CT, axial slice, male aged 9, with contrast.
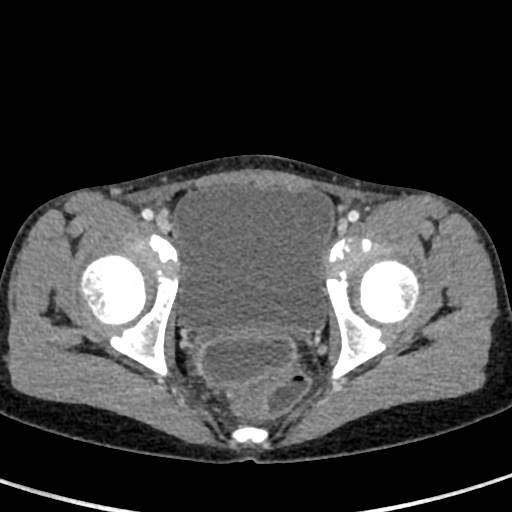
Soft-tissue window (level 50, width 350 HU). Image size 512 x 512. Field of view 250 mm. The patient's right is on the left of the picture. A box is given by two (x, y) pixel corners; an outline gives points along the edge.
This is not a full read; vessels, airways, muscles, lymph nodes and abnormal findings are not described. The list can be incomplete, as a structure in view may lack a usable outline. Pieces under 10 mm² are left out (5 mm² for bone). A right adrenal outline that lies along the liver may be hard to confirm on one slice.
Anatomy:
The right femoral head is at outline (106, 255) (119, 255) (127, 258) (140, 272) (145, 287) (143, 309) (136, 317) (123, 324) (108, 324) (100, 321) (89, 308) (82, 293) (81, 282) (85, 269) (92, 261). The urinary bladder is at outline (226, 186) (310, 188) (330, 198) (333, 221) (321, 262) (326, 316) (318, 329) (306, 332) (245, 327) (199, 331) (184, 325) (180, 301) (181, 251) (175, 232) (174, 211) (192, 190). The large intestine is at outline (254, 329) (269, 329) (289, 334) (297, 350) (295, 363) (247, 387) (222, 390) (206, 383) (196, 367) (196, 355) (201, 345) (207, 339) (220, 334). Rectum: outline (295, 368) (308, 374) (311, 384) (303, 399) (284, 415) (270, 420) (247, 421) (233, 413) (231, 404) (243, 394) (259, 384). Left femoral head at outline (385, 260) (406, 265) (415, 275) (418, 285) (418, 296) (411, 313) (402, 321) (394, 323) (380, 322) (371, 318) (364, 311) (360, 300) (360, 289) (364, 275) (372, 266). The other bones are at outline (160, 276) (177, 281) (177, 289) (164, 330) (163, 355) (166, 368) (164, 374) (158, 373) (122, 353) (111, 344) (111, 339) (114, 336) (121, 337) (125, 330) (135, 326) (151, 311) (156, 302) (158, 287) (161, 283) (158, 279); outline (153, 235) (159, 236) (171, 245) (176, 252) (177, 258) (175, 261) (172, 259) (168, 259) (163, 262) (160, 259) (158, 252) (155, 251) (149, 243); (234, 428)-(266, 442); outline (342, 271) (345, 272) (344, 280) (347, 283) (345, 289) (349, 308) (369, 326) (380, 331) (378, 340) (385, 347) (340, 376) (333, 377) (342, 344) (338, 319) (326, 283) (329, 279) (340, 281) (342, 278) (339, 274); (329, 240)-(349, 261); (362, 239)-(371, 251). Skin surface: outline (245, 154) (281, 156) (363, 180) (425, 190) (443, 196) (470, 212) (490, 236) (510, 287) (510, 410) (442, 435) (397, 447) (312, 463) (273, 466) (204, 466) (140, 455) (76, 441) (1, 417) (1, 261) (28, 216) (47, 201) (73, 190) (129, 180) (203, 160).